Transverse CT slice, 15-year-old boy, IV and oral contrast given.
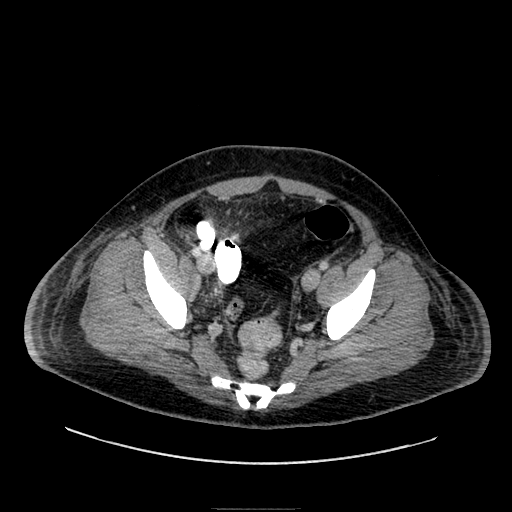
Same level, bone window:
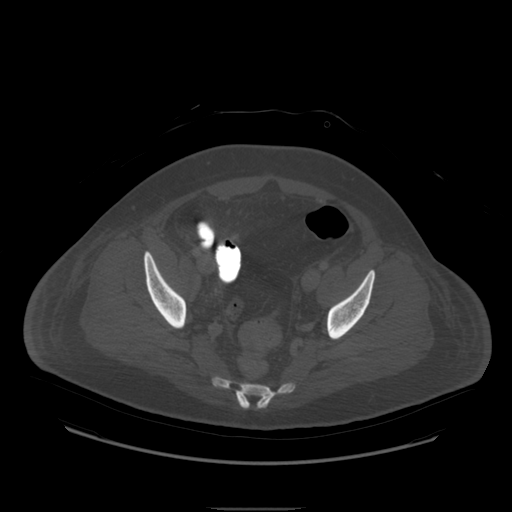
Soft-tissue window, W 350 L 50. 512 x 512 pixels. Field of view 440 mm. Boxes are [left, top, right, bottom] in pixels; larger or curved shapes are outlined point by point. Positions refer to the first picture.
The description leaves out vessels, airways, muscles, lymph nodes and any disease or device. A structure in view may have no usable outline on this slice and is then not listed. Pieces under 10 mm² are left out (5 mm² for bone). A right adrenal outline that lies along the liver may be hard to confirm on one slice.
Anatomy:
[{"structure": "small intestine", "location": ["outline 201,220 208,221 218,231 237,233 239,235 242,251 241,266 237,276 230,283 224,283 218,277 214,255 211,252 200,248 198,245 195,226 197,222"]},
{"structure": "large intestine", "location": ["[226, 297, 245, 321]", "[302, 203, 351, 241]"]},
{"structure": "rectum", "location": ["[236, 316, 281, 379]"]},
{"structure": "skeleton", "location": ["outline 147,250 153,256 158,269 165,280 185,300 186,321 181,328 172,327 156,309 149,296 145,283 143,266 143,255", "[212, 376, 230, 388]", "outline 290,382 294,385 293,390 285,393 276,393 265,407 259,408 256,405 261,398 260,395 253,393 245,394 244,395 249,402 249,406 247,408 243,408 239,404 236,397 236,390 239,390 241,388 241,383 264,385 267,386 273,392 276,392 283,384", "outline 371,269 375,272 375,278 370,301 364,314 353,327 341,337 338,339 332,339 328,335 326,329 326,318 329,309 334,304 348,296 359,285"]},
{"structure": "outer skin contour", "location": ["outline 232,144 319,150 344,160 376,182 397,203 433,257 464,281 481,302 491,337 489,358 481,375 464,387 367,419 337,425 244,429 145,411 77,385 37,365 26,348 24,319 34,289 51,266 101,216 148,177 197,152"]}]